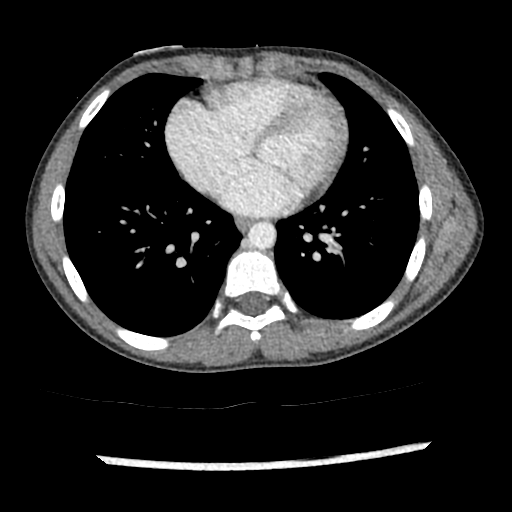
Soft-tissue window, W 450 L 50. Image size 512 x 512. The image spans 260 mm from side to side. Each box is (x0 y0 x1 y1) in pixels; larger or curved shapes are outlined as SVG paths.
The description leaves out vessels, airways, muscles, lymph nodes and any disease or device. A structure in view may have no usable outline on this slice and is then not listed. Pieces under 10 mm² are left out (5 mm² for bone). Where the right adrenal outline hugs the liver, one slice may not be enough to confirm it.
Axial CT image, female aged 10, with intravenous contrast.
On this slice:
The vertebral canal is at (242 293 263 314). The right lung is at outline M147 74L199 80L176 99L167 113L163 125L165 150L179 178L226 212L241 236L227 259L223 279L205 316L189 329L174 335L141 333L111 319L88 292L70 258L64 234L66 183L84 131L117 90Z with a hole M120 205L131 209L137 207L141 213L127 212Z with a hole M194 229L200 233V238L190 255L189 233Z with a hole M170 242L176 245L178 252L166 255L163 249Z with a hole M142 245L150 248L146 251L145 263L135 270L133 268L142 254H134L133 251Z with a hole M182 253L188 264L177 268L175 258Z. Left lung: outline M323 74H334L348 80L386 114L405 144L417 185V230L405 268L397 284L380 303L352 317H323L305 309L290 293L276 265L278 223L315 204L317 208L313 214L324 212L327 205L321 200L338 177L350 149L346 110L321 79Z with a hole M324 223L334 225L342 233L337 240L344 248L345 268L339 257L327 253L316 238L310 244L301 238L304 230L315 234Z with a hole M314 249L322 255L320 262H315L310 256Z. Heart at outline M287 72L310 76L333 95L345 116L347 148L333 179L316 200L279 219L255 220L244 213L220 207L181 177L166 147L165 125L174 105L196 88L221 80Z. Esophagus: (235 215 252 233). Bone at (51 185 64 220); outline M65 257L73 265L83 284L86 293L85 300H82L77 296L68 281L63 268V259Z; outline M105 90H107L108 93L102 105L91 119L83 127H81L80 120L82 115L88 106Z; (118 330 167 350); (214 303 220 317); outline M273 306H277L282 311L284 316L282 319L270 322L258 329L256 331L260 335L258 339L253 340L250 337L253 331L252 330L237 324H228L218 329L220 322L232 310L245 316L255 317L264 314Z; (225 252 279 296); (284 293 295 311); outline M389 301L392 302L393 305L388 314L381 321L371 327L364 329H355L352 327V324L356 319Z; (388 109 413 144); outline M422 238L425 244L424 256L417 273L410 280L406 274V269L414 247Z; (419 186 432 219). Body surface (skin) at outline M162 46H295L327 50L363 64L400 90L449 145L465 170L481 207L483 233L479 249L456 287L430 312L389 339L342 359L317 365L217 372L177 371L130 359L83 331L55 301L34 265L26 236L28 194L48 144L84 95L122 61L143 50Z.